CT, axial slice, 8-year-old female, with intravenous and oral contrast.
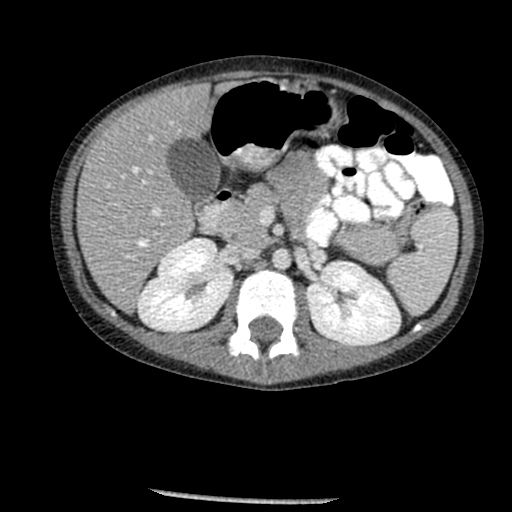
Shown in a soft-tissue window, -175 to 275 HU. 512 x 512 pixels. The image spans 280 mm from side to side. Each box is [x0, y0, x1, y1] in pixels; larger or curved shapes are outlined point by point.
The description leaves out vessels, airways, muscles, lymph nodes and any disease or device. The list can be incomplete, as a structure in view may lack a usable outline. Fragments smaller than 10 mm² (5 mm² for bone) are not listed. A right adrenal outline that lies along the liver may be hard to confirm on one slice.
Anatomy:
Liver: outline 214,79 233,79 234,82 215,97 208,130 196,136 174,136 164,148 169,179 191,204 192,230 155,260 141,284 135,310 125,311 100,288 80,247 78,183 86,154 102,132 144,100 174,88
Right kidney: outline 197,237 207,238 216,244 217,264 232,274 231,287 225,300 206,323 194,329 170,332 149,327 138,312 144,286 158,277 160,259 169,250
Gallbladder: outline 190,137 201,138 213,152 218,165 215,192 211,198 205,201 194,200 179,188 167,166 167,150 169,146 177,139
Duodenum: [199, 185, 238, 234]
Stomach: outline 258,79 321,90 328,96 333,112 325,126 297,133 266,169 243,171 230,166 215,151 211,120 224,92
Pancreas: [228, 184, 276, 252]; [336, 225, 398, 263]
Spinal canal: [249, 317, 281, 341]
Small intestine: outline 350,94 360,94 388,106 420,132 439,155 451,181 454,199 450,204 441,204 423,195 412,194 403,202 397,215 374,218 362,225 342,226 327,242 316,246 290,232 280,211 278,195 267,177 289,151 305,139 326,131 336,103
Left kidney: outline 335,260 352,262 382,283 401,316 401,325 396,334 375,343 354,345 331,339 314,327 307,289 322,275 324,267
Spleen: outline 438,208 447,208 455,214 455,255 447,280 433,304 423,313 413,315 391,287 388,271 396,260 413,255 416,248 411,236 414,224 424,214
Large intestine: outline 416,197 423,198 429,201 432,204 432,207 420,213 411,221 409,227 410,243 407,246 403,246 401,243 401,237 398,230 398,223 406,204 411,199
Bones: outline 265,270 279,273 291,282 296,312 291,330 297,355 282,353 270,357 269,352 281,340 284,328 274,317 266,313 258,315 247,325 249,340 256,346 258,356 254,358 246,353 240,352 233,355 230,352 230,338 238,328 236,307 240,289 248,277
Skin surface: outline 245,55 316,60 366,76 423,111 447,135 465,161 477,188 483,219 479,270 470,299 457,323 418,360 374,376 330,385 280,391 235,387 171,373 120,353 90,330 68,299 52,248 50,202 58,166 73,138 102,108 145,82 193,64